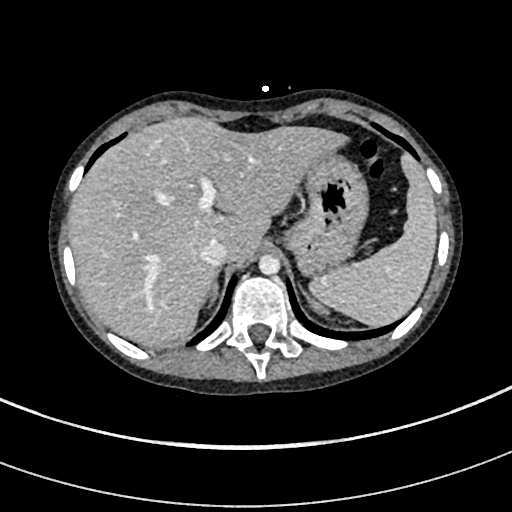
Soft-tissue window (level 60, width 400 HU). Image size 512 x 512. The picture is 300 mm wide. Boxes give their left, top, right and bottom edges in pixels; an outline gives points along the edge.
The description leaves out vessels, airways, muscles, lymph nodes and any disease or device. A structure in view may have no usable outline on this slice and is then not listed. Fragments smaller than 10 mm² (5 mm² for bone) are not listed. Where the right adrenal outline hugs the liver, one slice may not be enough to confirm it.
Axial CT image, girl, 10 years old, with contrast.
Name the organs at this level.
Spinal canal, right lung, left lung, liver, spleen, stomach, large intestine, right adrenal gland and left adrenal gland.
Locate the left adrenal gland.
Outline (298, 282) (310, 296) (329, 310) (328, 314) (319, 315) (313, 310) (300, 290).
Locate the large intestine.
Outline (365, 138) (372, 138) (377, 142) (379, 146) (379, 154) (384, 159) (385, 162) (384, 174) (381, 178) (376, 180) (370, 178) (368, 170) (358, 151) (359, 143).
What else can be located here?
- Spinal canal: left=250, top=325, right=267, bottom=342
- Right lung: left=91, top=145, right=107, bottom=161; outline (233, 278) (235, 279) (235, 281) (229, 298) (229, 303) (223, 318) (208, 335) (198, 341) (193, 341) (193, 338) (212, 321) (219, 311) (224, 301) (228, 285)
- Left lung: outline (290, 290) (292, 291) (295, 301) (305, 318) (312, 324) (320, 328) (324, 328) (332, 332) (367, 332) (370, 330) (377, 330) (386, 327) (388, 329) (379, 335) (375, 335) (372, 337) (364, 337) (362, 339) (340, 339) (337, 337) (328, 337) (325, 335) (321, 335) (319, 333) (315, 333) (311, 331) (296, 316) (290, 300); left=395, top=138, right=412, bottom=151
- Liver: outline (180, 117) (202, 118) (241, 133) (260, 133) (284, 126) (319, 127) (344, 134) (349, 140) (306, 170) (283, 212) (271, 217) (268, 229) (245, 261) (226, 263) (220, 268) (199, 304) (193, 329) (171, 343) (148, 346) (112, 331) (85, 305) (77, 288) (76, 263) (68, 243) (67, 214) (79, 185) (105, 153) (148, 126)
- Spleen: outline (404, 154) (421, 166) (433, 198) (436, 214) (433, 257) (427, 279) (414, 305) (389, 323) (369, 325) (327, 306) (310, 291) (308, 285) (315, 279) (369, 258) (402, 236) (408, 219) (406, 197) (409, 187) (400, 159)
- Stomach: outline (332, 154) (349, 159) (365, 179) (368, 214) (348, 260) (332, 271) (306, 277) (298, 269) (293, 252) (284, 247) (283, 233) (308, 211) (306, 174) (309, 169)
- Right adrenal gland: left=201, top=279, right=218, bottom=307
- Bones: outline (67, 247) (69, 248) (72, 254) (74, 262) (75, 272) (74, 282) (72, 284) (69, 281) (66, 274) (63, 261) (63, 253); left=69, top=166, right=83, bottom=190; outline (108, 334) (112, 334) (135, 346) (144, 352) (147, 355) (147, 357) (138, 359) (125, 354) (109, 340) (107, 335); outline (224, 322) (226, 322) (229, 326) (230, 333) (228, 336) (208, 350) (199, 350) (197, 348) (198, 344) (212, 334); outline (253, 278) (268, 280) (282, 290) (287, 317) (286, 333) (284, 335) (278, 325) (272, 341) (284, 343) (287, 351) (294, 354) (296, 352) (292, 343) (294, 341) (301, 348) (297, 355) (287, 357) (279, 347) (271, 348) (267, 346) (265, 343) (272, 328) (260, 321) (247, 326) (247, 334) (252, 343) (250, 346) (241, 351) (236, 346) (227, 343) (234, 333) (232, 319) (237, 289) (246, 280); outline (267, 352) (269, 357) (264, 368) (265, 377) (259, 378) (257, 376) (254, 365) (245, 353) (262, 354); outline (294, 320) (303, 328) (313, 334) (325, 338) (340, 340) (345, 342) (346, 345) (339, 349) (332, 350) (318, 347) (300, 337) (293, 335) (290, 331) (290, 324); outline (417, 308) (421, 308) (421, 313) (415, 323) (403, 335) (397, 338) (393, 338) (392, 334) (395, 329); left=427, top=169, right=441, bottom=192; left=438, top=232, right=448, bottom=265
- Skin surface: outline (314, 88) (352, 92) (384, 106) (404, 120) (447, 169) (461, 204) (463, 242) (453, 284) (435, 320) (406, 351) (386, 365) (330, 387) (301, 393) (241, 397) (201, 395) (156, 385) (115, 365) (72, 322) (58, 292) (50, 262) (50, 206) (70, 157) (109, 118) (127, 106) (161, 92) (186, 90) (237, 101) (260, 101)